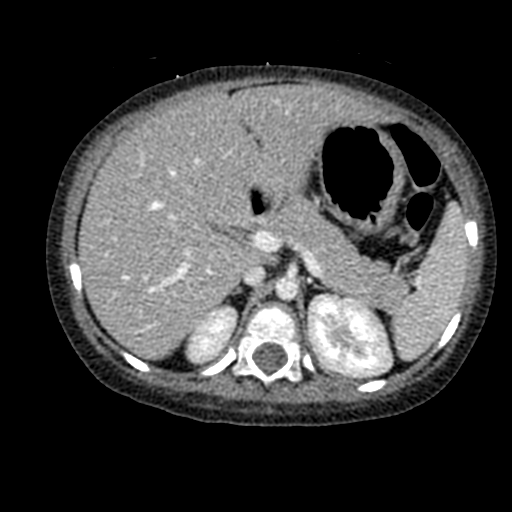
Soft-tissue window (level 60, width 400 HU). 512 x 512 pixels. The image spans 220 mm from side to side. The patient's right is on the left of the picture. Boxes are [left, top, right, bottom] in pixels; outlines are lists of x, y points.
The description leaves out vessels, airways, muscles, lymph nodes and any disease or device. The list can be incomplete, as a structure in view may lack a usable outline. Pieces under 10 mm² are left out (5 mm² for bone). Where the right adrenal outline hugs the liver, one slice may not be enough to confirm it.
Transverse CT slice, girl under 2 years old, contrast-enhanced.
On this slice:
| Structure | Location |
|---|---|
| Liver | outline 278,85 308,85 336,90 391,115 370,120 336,120 316,127 307,177 299,188 279,202 272,215 282,236 279,262 247,267 237,285 201,315 169,354 150,358 138,355 113,335 98,316 78,262 81,219 96,174 114,147 129,132 164,110 202,96 225,94 229,97 247,88; area 83.1 cm² |
| Right kidney | [184, 305, 238, 363]; area 3.8 cm² |
| Duodenum | [247, 184, 269, 217]; area 1.1 cm² |
| Vertebral canal | [252, 342, 288, 375] |
| Pancreas | outline 296,195 302,195 317,212 339,228 364,260 406,283 409,290 393,311 386,311 327,286 315,254 297,237 285,232 278,222 286,202; area 10.6 cm² |
| Left kidney | outline 318,294 349,298 375,310 387,334 394,359 387,371 372,377 354,378 332,371 318,360 308,334 308,304; area 10.4 cm² |
| Stomach | outline 344,122 368,122 375,126 403,171 403,187 393,214 382,228 369,234 360,233 339,220 326,204 320,185 318,134 323,128; area 14.1 cm² |
| Large bowel | outline 396,121 411,126 424,136 443,162 442,173 432,191 436,199 435,210 413,246 404,245 397,237 397,225 403,218 406,197 413,188 387,133 378,125; area 7.3 cm² |
| Spleen | outline 452,199 456,201 461,214 466,245 466,270 459,298 438,337 421,353 404,360 396,351 393,318 416,289 419,270; area 11.4 cm² |
| Bone | [70, 264, 81, 290]; [124, 353, 148, 371]; [203, 348, 235, 375]; outline 274,307 285,313 293,324 293,334 289,340 298,346 298,378 292,380 283,375 266,382 252,373 237,374 234,367 239,360 238,348 242,339 251,335 248,331 251,321 261,310 with a hole 264,341 280,343 288,355 286,364 269,377 256,366 251,358 254,349; [359, 380, 384, 391]; [439, 314, 459, 346]; [465, 221, 477, 246] |
| Body surface (skin) | outline 234,64 317,66 355,72 387,82 439,113 475,157 489,190 495,219 497,259 493,294 483,326 467,357 450,381 425,402 396,415 329,426 256,427 197,421 145,405 110,389 90,372 66,337 50,296 45,244 54,193 70,154 97,122 141,90 201,68 |